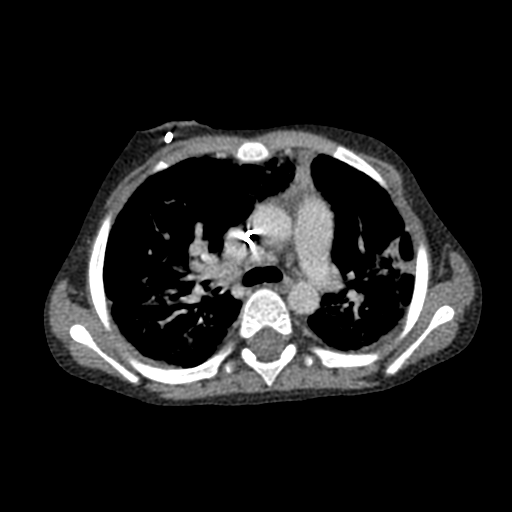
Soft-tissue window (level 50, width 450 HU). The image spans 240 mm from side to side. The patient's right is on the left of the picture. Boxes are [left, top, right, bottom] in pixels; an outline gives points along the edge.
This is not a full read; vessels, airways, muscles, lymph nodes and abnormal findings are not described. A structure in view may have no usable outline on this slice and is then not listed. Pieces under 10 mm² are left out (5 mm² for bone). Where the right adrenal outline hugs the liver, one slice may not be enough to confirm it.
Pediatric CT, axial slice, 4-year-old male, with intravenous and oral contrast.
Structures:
Right lung: outline 191,158 212,158 230,168 257,166 268,177 273,173 284,175 285,182 283,186 282,181 274,193 261,198 248,192 250,211 245,218 227,226 218,235 220,244 214,248 204,234 205,223 197,219 192,226 193,237 187,245 187,264 168,265 179,274 175,281 182,285 162,287 149,283 148,275 138,280 151,293 137,306 164,306 168,309 176,306 161,319 144,319 142,334 150,324 156,324 162,331 178,317 185,317 176,331 181,336 179,340 186,341 195,350 201,334 211,328 224,331 207,356 199,356 194,364 181,365 147,355 126,336 112,313 114,301 106,292 104,266 112,229 134,193 152,176 with a hole 150,213 158,227 170,233 168,242 153,229; outline 221,296 230,296 239,303 237,314 228,325 218,325 213,323 211,320 216,315 204,306 205,302 209,300 216,300
Vertebral canal: outline 264,328 270,328 280,334 283,338 283,346 277,357 263,360 257,356 250,344 255,334
Esophagus: [275, 282, 288, 294]
Thymus: outline 302,149 308,150 315,154 309,163 308,170 314,186 314,190 312,192 300,188 293,188 291,186 296,175 297,154 298,151
Left lung: outline 322,154 361,172 385,191 411,245 411,255 407,259 400,252 402,235 393,237 374,254 374,260 360,279 367,282 379,276 392,275 395,286 391,291 398,297 399,282 404,276 410,276 409,300 403,303 399,299 397,302 400,316 384,332 367,336 367,332 362,331 345,348 329,343 308,323 314,315 336,318 349,314 353,325 362,318 360,309 367,311 370,308 363,304 367,295 350,285 356,279 356,273 352,269 342,272 332,257 336,212 312,175 312,163 with a hole 358,217 363,224 362,236 367,252 364,256 357,249
Bone: outline 76,324 83,326 96,346 104,354 135,376 137,380 131,381 95,350 85,344 76,341 70,334 70,328; outline 107,219 109,222 109,226 103,253 101,278 108,328 105,326 96,311 92,300 89,283 89,266 94,244 104,222; outline 228,351 219,362 216,371 213,375 182,383 167,383 152,379 140,372 131,363 131,360 133,360 140,364 162,370 188,369 195,368 215,356; [156, 162, 166, 170]; [227, 364, 232, 370]; [238, 143, 267, 161]; outline 265,289 274,292 282,301 287,310 290,331 284,334 272,326 265,324 249,337 245,337 241,334 241,328 246,303 252,294; outline 291,344 295,348 294,354 290,360 275,375 270,384 268,384 263,376 248,364 242,356 242,351 246,348 255,356 257,362 267,364 278,360 285,348; [306, 357, 313, 365]; outline 315,350 325,350 344,355 374,354 376,355 376,358 365,365 330,367 323,363 322,359; outline 339,147 351,152 363,160 379,175 383,182 380,182 361,169 336,157 334,153; outline 445,305 449,306 453,310 452,317 449,320 440,323 431,329 399,367 393,372 388,372 388,368 427,329 436,311; outline 420,248 423,248 425,251 427,260 427,284 425,297 417,319 411,328 404,335 402,335 406,326 408,312 414,294 416,281 416,263
Body surface (skin): outline 176,121 229,129 319,124 365,134 388,146 408,167 475,268 481,287 481,310 471,339 450,358 388,389 253,405 157,405 128,397 68,372 54,357 45,334 44,308 52,283 101,184 125,146 144,130